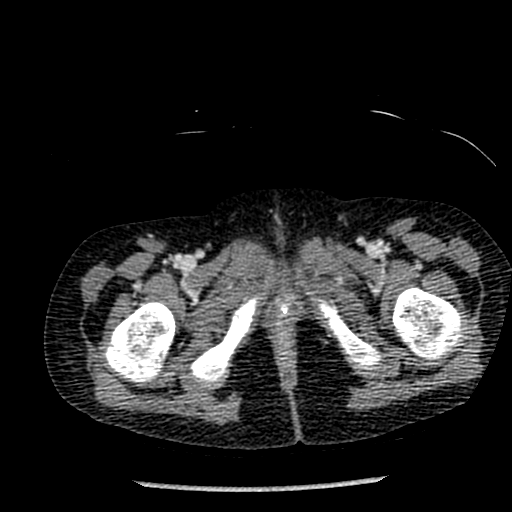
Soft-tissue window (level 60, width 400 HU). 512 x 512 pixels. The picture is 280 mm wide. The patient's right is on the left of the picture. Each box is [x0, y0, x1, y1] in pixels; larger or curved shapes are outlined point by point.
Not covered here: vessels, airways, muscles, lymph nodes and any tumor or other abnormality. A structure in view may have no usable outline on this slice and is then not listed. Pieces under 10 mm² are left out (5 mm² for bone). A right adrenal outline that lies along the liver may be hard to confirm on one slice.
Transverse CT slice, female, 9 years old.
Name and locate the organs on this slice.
Right proximal femur: outline 149,303 161,304 170,312 174,331 157,374 147,381 134,381 115,370 108,362 106,353 114,330 138,309. The left proximal femur is at outline 410,288 446,301 459,316 460,330 457,339 448,351 436,359 426,359 417,355 404,342 394,324 393,314 396,302 401,293. Other bones at outline 252,299 255,299 254,312 251,316 252,320 249,323 247,331 229,356 224,371 214,380 207,380 194,375 191,368 192,364 205,352 218,345 224,339 230,328 235,312; outline 321,304 325,304 331,308 334,308 336,310 336,314 347,328 360,340 375,349 379,356 379,359 376,363 367,367 360,367 352,359 352,356 346,352 346,349 342,345 339,338 330,327 330,318 324,316 324,313 320,307. Outer skin contour at outline 286,187 312,188 342,198 382,196 440,202 465,212 489,233 510,259 510,298 485,368 463,402 439,416 364,441 230,451 180,445 138,435 100,423 63,399 48,373 44,355 44,324 56,281 69,257 86,238 119,224 198,214 242,192.